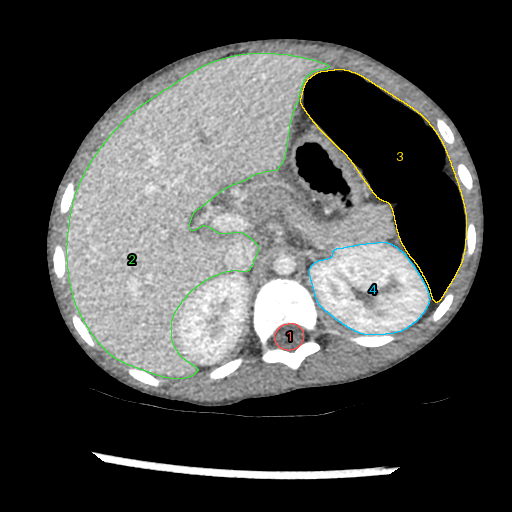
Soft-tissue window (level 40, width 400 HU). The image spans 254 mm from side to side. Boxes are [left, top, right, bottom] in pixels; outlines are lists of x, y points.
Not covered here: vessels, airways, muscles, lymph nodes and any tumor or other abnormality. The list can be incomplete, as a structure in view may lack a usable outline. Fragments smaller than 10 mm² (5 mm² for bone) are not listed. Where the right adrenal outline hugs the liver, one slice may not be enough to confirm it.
CT, axial slice, boy aged 9, contrast-enhanced.
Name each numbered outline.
1: spinal canal
2: liver
3: large intestine
4: left kidney
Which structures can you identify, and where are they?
Spinal canal at [274, 323, 303, 350]. Liver: outline 247,53 288,54 316,60 329,67 313,71 303,81 289,125 285,156 278,169 257,173 225,188 193,213 189,223 191,230 205,225 219,233 242,232 258,245 258,250 249,270 226,271 210,277 181,302 171,321 171,339 179,354 198,370 184,378 162,377 110,355 91,334 78,312 72,297 66,259 72,201 92,158 135,109 201,66. The stomach is at outline 308,130 328,141 355,174 362,189 363,201 352,211 339,214 329,210 293,175 290,169 290,153 298,137. Pancreas: outline 265,187 284,189 300,209 318,223 342,218 366,205 381,204 389,212 394,235 386,240 319,247 292,226 281,213 264,214 255,207 252,196. Large intestine at outline 334,69 355,72 412,107 429,122 445,147 465,207 466,239 462,262 437,302 432,299 422,273 400,241 390,205 376,197 347,156 317,127 300,103 307,79 317,72. Left adrenal gland at [301, 249, 329, 260]. The right kidney is at outline 231,273 243,275 248,283 243,331 233,349 220,361 207,366 196,364 185,357 176,345 173,332 175,318 197,289 219,276. Left kidney: outline 376,242 390,243 406,255 421,276 430,299 421,316 407,328 393,333 363,334 342,324 318,304 309,268 314,262 329,258 336,248. Bones: [53, 246, 66, 277]; [60, 184, 74, 212]; [72, 316, 93, 345]; [129, 369, 158, 385]; [210, 359, 241, 378]; outline 277,279 295,281 308,292 316,311 315,323 311,329 295,322 282,323 265,342 262,342 254,327 254,305 262,287; outline 312,341 319,346 319,349 307,355 296,368 292,368 282,362 267,362 263,359 264,354 269,350 280,349 292,353 302,344; [353, 335, 393, 347]; [433, 294, 452, 320]; [437, 120, 453, 143]; [458, 164, 472, 188]; [467, 224, 476, 253]. Skin surface at outline 267,39 315,40 357,50 408,80 444,112 469,153 479,183 481,245 475,273 463,302 445,327 419,350 378,373 350,382 298,389 224,406 192,405 153,397 125,385 97,365 76,341 60,313 47,258 48,225 54,198 66,169 88,132 103,113 139,81 176,60 204,50.